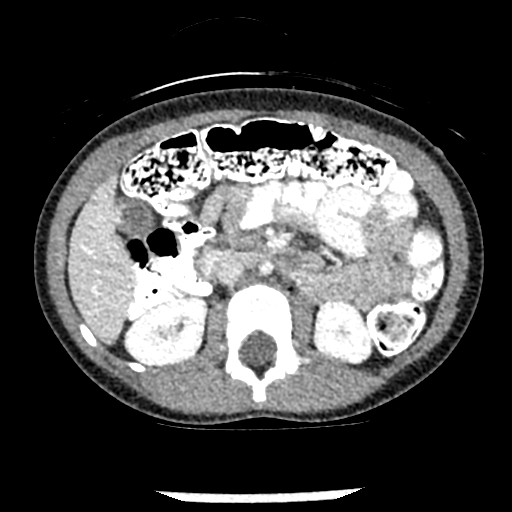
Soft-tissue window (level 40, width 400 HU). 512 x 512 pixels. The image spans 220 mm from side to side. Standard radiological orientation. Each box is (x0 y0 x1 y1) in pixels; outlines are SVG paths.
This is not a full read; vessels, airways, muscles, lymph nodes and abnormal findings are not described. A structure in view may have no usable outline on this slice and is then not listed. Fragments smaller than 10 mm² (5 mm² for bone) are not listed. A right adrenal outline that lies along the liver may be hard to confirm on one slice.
CT, axial slice, female aged 3, with intravenous and oral contrast.
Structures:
The liver is at outline M116 172L113 224L131 264L133 282L121 331L111 346L93 333L78 310L70 291L67 256L72 228L82 207L97 186Z. Gallbladder at (119 201 153 235). The duodenum is at outline M217 237L252 240L270 249L294 246L302 254L301 268L294 276L283 279L277 275L273 263L268 259L261 261L253 269H250L239 259L230 258L225 259L220 264L214 279L207 277L199 271L198 259L204 244Z. The small intestine is at outline M286 177L322 181L333 189L351 184L378 196L387 192L413 193L419 213L413 219L415 225L405 255L411 268L409 296L401 300L378 301L364 312L343 299H326L317 304L290 280L302 269V251L308 249L321 255L326 272L350 264V257L313 235L283 223L268 222L245 233L226 234L219 218L215 225H204L199 220L202 203L219 183L257 186Z. Large intestine at outline M258 116L304 121L378 146L396 159L398 168L411 174L415 187L406 193L389 190L376 194L353 183L333 187L322 179L291 175L258 184L215 181L192 199L197 220L204 226L213 227L216 232L202 243L196 259L197 272L214 282L213 292L208 297L184 296L160 302L127 321L135 276L121 238L147 234L161 223L162 216L149 202L128 197L121 191L119 178L122 166L152 144L182 131L191 128L200 131L216 123L237 125L246 118Z; outline M421 223L433 225L443 238L444 280L438 292L424 303L426 320L412 344L400 353L384 357L376 348L366 316L377 304L401 302L410 298L413 270L407 256L415 230Z. Right kidney: outline M181 298H201L207 302L203 336L197 351L183 361L163 366L147 365L132 357L124 346V336L132 322L155 306Z. Left kidney at outline M329 301L347 302L360 313L372 343V351L364 362L352 364L334 359L321 353L315 346L313 334L316 316L320 306Z. Bones at (80 325 95 345); (130 363 143 371); outline M257 284L277 290L287 300L291 321V344L299 358L293 373L275 379L265 387V398L262 401L254 399L250 385L234 379L226 370L229 353L226 335L228 305L237 292Z with a hole M255 329H261L271 335L277 345L276 363L262 380L243 366L237 357L241 341Z. Skin surface at outline M237 86L308 88L354 98L393 114L420 131L444 154L473 201L481 229L483 273L479 297L465 331L448 356L428 376L398 397L364 413L323 422L252 419L202 426L159 419L124 404L87 376L55 335L40 305L34 276L38 221L52 187L79 150L105 126L141 106L189 92Z.